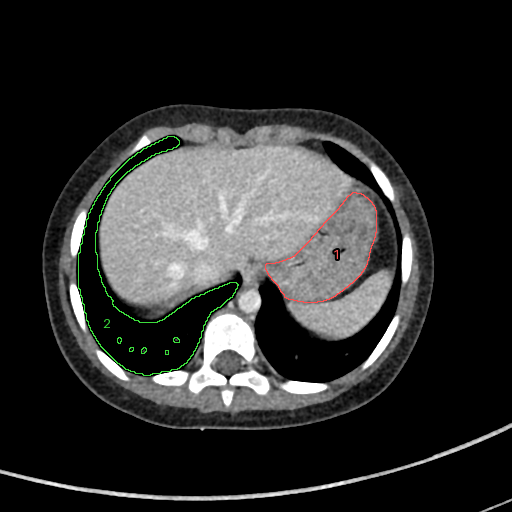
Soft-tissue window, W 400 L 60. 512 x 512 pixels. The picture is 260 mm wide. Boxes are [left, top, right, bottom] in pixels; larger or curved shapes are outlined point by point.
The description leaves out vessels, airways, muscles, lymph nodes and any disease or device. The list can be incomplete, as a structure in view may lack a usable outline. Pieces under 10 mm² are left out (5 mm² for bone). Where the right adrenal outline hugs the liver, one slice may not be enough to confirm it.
Transverse CT slice, 4-year-old female, contrast given.
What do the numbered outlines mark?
1: stomach
2: right lung
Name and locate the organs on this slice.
[{"structure": "spinal canal", "location": ["[216, 352, 239, 374]"]},
{"structure": "right lung", "location": ["outline 167,136 176,137 179,144 136,165 107,196 95,233 97,268 105,290 120,311 140,322 156,322 195,296 229,282 238,285 232,297 210,313 199,342 186,363 170,371 143,375 117,363 90,330 78,288 78,253 88,213 110,177 137,152"]},
{"structure": "left lung", "location": ["outline 396,279 399,292 389,323 366,358 346,373 328,381 291,379 277,371 262,351 255,327 262,306 261,287 271,286 278,292 287,316 306,336 335,342 355,335 376,316", "outline 329,142 342,148 362,163 370,172 379,191 375,190 366,183 343,170 327,152 325,144"]},
{"structure": "esophagus", "location": ["[241, 263, 264, 283]"]},
{"structure": "liver", "location": ["outline 255,146 286,146 316,154 347,176 352,181 351,186 306,241 290,255 275,260 250,256 234,269 202,262 194,269 192,287 172,299 141,305 123,298 107,278 99,249 99,230 106,206 122,181 164,154 198,149 244,150"]},
{"structure": "spleen", "location": ["outline 385,269 390,271 390,284 383,301 370,319 352,333 337,336 319,333 301,323 290,311 288,304 291,302 320,304 337,300 352,292 372,274"]},
{"structure": "stomach", "location": ["outline 352,192 363,194 376,210 376,232 365,268 352,283 329,299 303,302 284,297 268,275 265,264 293,256"]},
{"structure": "bones", "location": ["[70, 212, 85, 255]", "[70, 284, 84, 328]", "[97, 351, 127, 379]", "[135, 136, 149, 149]", "[153, 371, 187, 385]", "outline 224,314 233,314 248,325 253,337 253,356 248,361 234,349 223,349 215,355 209,367 222,375 226,382 223,385 206,385 195,393 189,388 189,384 192,376 203,366 206,330 215,318", "[222, 390, 232, 405]", "outline 251,370 263,376 267,380 269,388 264,394 260,394 251,387 246,385 232,385 230,383 230,378 233,375 249,372", "[282, 381, 326, 394]", "outline 396,316 398,318 398,322 386,346 368,366 364,367 364,364 368,360", "[371, 165, 393, 199]", "[402, 237, 412, 281]"]},
{"structure": "skin surface", "location": ["outline 175,104 247,109 308,108 332,112 355,122 373,135 407,176 419,198 431,235 431,297 423,325 404,365 392,382 363,406 332,419 283,429 172,429 143,421 106,403 83,384 64,359 50,324 42,274 44,235 52,209 75,170 113,131 144,112"]}]